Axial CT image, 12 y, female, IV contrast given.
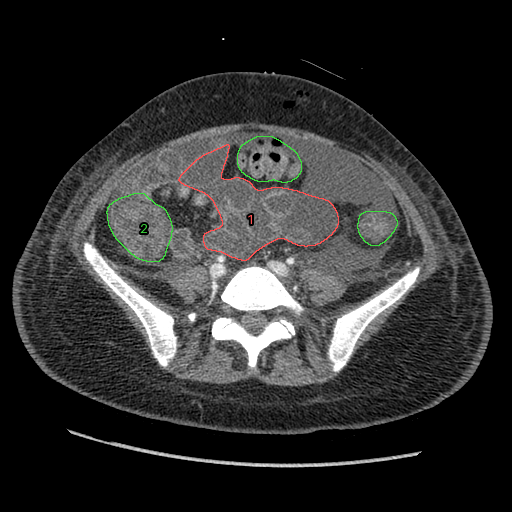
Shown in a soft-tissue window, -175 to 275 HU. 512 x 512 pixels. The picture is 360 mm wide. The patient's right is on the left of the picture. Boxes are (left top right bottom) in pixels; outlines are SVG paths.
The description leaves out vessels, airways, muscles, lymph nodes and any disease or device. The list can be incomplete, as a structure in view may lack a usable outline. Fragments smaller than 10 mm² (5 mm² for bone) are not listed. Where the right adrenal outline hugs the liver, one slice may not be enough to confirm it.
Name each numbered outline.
1: small intestine
2: large intestine
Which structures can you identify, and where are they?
- Small intestine: outline M226 144L229 148L222 178L239 177L258 190L282 187L328 200L338 216V224L332 234L320 243L307 246L278 238L246 260L207 249L203 235L222 224L220 215L206 194L178 179L196 159Z
- Large intestine: outline M133 193H144L156 204L163 207L170 218L171 237L165 255L159 261H146L135 257L115 238L108 225L106 211L109 204Z; outline M256 136H272L293 149L301 161V171L298 176L287 182L273 179L257 181L241 172L237 164L238 150L242 144Z; outline M365 211L390 212L395 216L397 220V225L394 231L384 242L379 245L368 244L363 240L358 232V218L359 215Z
- Bones: outline M85 244H89L106 264L133 290L171 316L175 350L173 355L167 359L166 365H162L155 356L147 331L136 313L104 281L87 259L84 251Z; outline M224 317L229 318L241 327L247 334L253 337L260 336L272 322H278L280 320L289 322L293 326L295 332L289 337L276 339L261 349L257 355L255 365L252 367L248 364V353L240 342L235 339L220 340L216 339L212 335L213 323L217 319Z; outline M250 267L263 268L272 273L301 309L299 311L290 306L280 304L269 309L246 310L238 309L225 302L221 298V295L226 286L239 271Z; outline M417 268L419 270L415 280L399 298L379 312L366 325L353 345L352 351L345 360V363L339 369L334 370V362L330 358L329 350L338 319L367 303Z
- Skin surface: outline M222 72L285 74L315 82L341 94L383 125L439 184L455 209L478 259L492 305L491 330L483 356L472 376L450 397L409 417L362 429H328L297 435L232 433L177 425L109 407L56 382L31 357L16 326L12 283L22 252L60 180L80 157L146 102L187 80Z